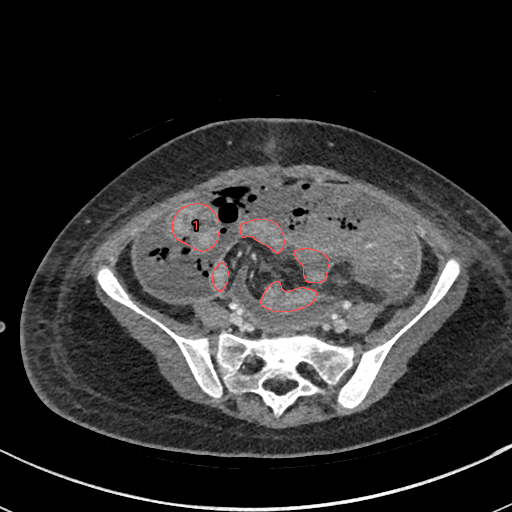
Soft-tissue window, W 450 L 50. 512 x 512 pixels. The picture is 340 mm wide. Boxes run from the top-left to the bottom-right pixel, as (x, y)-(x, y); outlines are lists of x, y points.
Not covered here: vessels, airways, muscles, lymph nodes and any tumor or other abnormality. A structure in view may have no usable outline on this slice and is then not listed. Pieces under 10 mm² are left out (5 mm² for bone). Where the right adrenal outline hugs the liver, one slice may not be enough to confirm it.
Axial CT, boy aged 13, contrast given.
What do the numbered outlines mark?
1: small intestine
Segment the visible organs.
- Small intestine: (172, 203)-(219, 251); (212, 262)-(228, 291); (240, 219)-(284, 253); (260, 281)-(316, 311); (294, 248)-(329, 282)
- Bones: outline (104, 268) (111, 272) (128, 299) (144, 313) (182, 338) (193, 340) (205, 338) (207, 340) (209, 358) (221, 387) (221, 393) (218, 397) (206, 392) (198, 383) (177, 342) (164, 329) (144, 315) (114, 299) (104, 290) (98, 280) (98, 274); outline (223, 333) (251, 341) (309, 336) (330, 346) (350, 348) (353, 356) (351, 365) (334, 383) (325, 381) (311, 363) (299, 361) (294, 367) (295, 372) (318, 390) (299, 395) (278, 414) (259, 393) (228, 387) (224, 379) (229, 373) (228, 369) (221, 365) (217, 356) (220, 335) with a hole (248, 353) (261, 356) (267, 362) (266, 366) (255, 373) (242, 374) (237, 369) with a hole (272, 372) (285, 373) (296, 379) (299, 386) (284, 396) (265, 391) (261, 383); outline (450, 260) (453, 260) (458, 265) (459, 271) (447, 291) (391, 345) (362, 400) (351, 408) (343, 406) (338, 400) (340, 392) (355, 373) (364, 353) (390, 340) (425, 307) (446, 264)
- Skin surface: outline (238, 118) (311, 118) (358, 130) (440, 173) (509, 226) (510, 387) (421, 431) (346, 453) (296, 459) (209, 457) (150, 449) (105, 437) (53, 412) (32, 387) (20, 350) (20, 315) (24, 299) (50, 246) (93, 197) (140, 158) (185, 132) (212, 122)